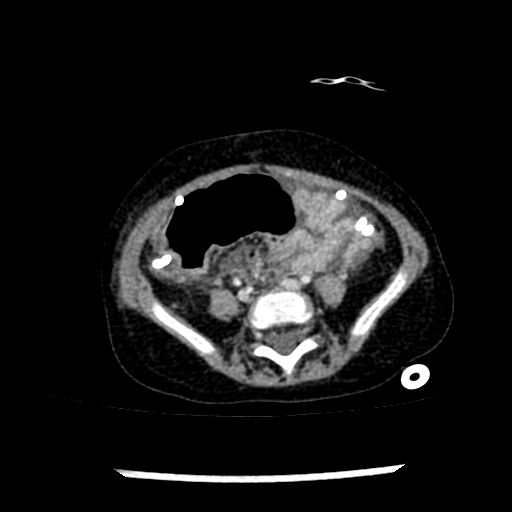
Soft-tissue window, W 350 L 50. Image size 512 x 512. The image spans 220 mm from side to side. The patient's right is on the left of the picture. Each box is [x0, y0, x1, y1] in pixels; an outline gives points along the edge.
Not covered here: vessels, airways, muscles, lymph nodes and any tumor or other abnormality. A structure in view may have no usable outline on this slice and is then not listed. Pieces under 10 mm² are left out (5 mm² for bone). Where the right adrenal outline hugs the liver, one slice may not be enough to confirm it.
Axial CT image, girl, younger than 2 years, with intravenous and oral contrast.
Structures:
| Organ or tissue | Where |
|---|---|
| Spinal canal | [271, 332, 295, 355] |
| Small intestine | outline 300,188 342,189 351,193 384,226 385,251 375,247 353,270 293,274 288,263 300,243 301,216 295,194 |
| Large intestine | outline 241,171 272,174 294,194 299,211 299,238 295,251 282,261 261,266 233,265 228,262 224,250 216,249 204,274 191,274 179,283 170,283 154,275 149,268 149,246 171,202 192,188 |
| Skeleton | outline 156,305 159,306 177,322 203,338 211,346 212,350 208,352 202,351 178,331 164,323 154,312 154,307; [253, 292, 309, 327]; outline 308,339 310,339 316,344 315,347 305,351 298,358 289,372 273,359 264,355 256,355 254,353 254,351 258,347 265,346 272,349 281,356 287,356 302,342; outline 399,274 402,276 404,280 404,283 400,289 380,309 368,328 363,333 354,333 356,325 361,317 390,287 |
| Outer skin contour | outline 275,130 306,132 332,140 366,160 405,191 427,221 451,283 451,317 445,332 430,349 387,380 352,393 289,401 269,398 198,401 141,383 121,365 114,351 102,294 102,253 116,212 144,174 167,154 195,142 |